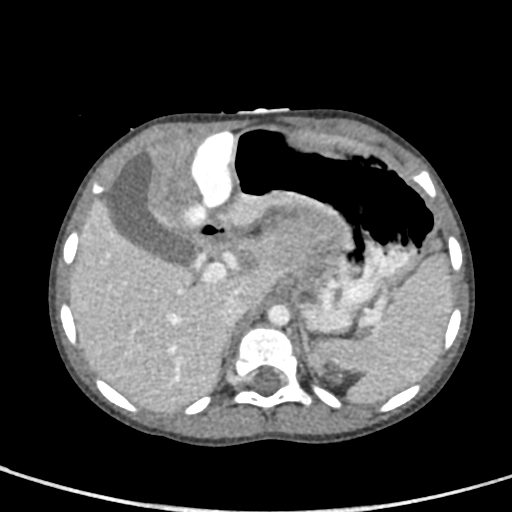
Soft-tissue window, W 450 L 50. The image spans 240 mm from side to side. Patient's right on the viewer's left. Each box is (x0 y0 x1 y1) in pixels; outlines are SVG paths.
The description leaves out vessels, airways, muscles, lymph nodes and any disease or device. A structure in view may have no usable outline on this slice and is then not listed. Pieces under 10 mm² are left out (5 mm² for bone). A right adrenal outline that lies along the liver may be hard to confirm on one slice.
Pediatric CT, axial slice, 3-year-old girl, with contrast.
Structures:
Spinal canal: outline M260 367H267L275 370L281 376L282 379L278 388L269 395H264L260 393L250 383V379L253 373Z. The liver is at outline M99 199L113 231L121 240L157 260L187 271L199 283L210 285L242 276L262 264L273 265L280 272V277L256 307L248 309L237 298L227 299L221 304L219 312L227 330L217 384L183 410L159 412L126 397L92 369L80 344L70 302V286L82 226L90 208Z; (150 204 177 227); outline M300 130L326 132L346 136L355 140L359 145L358 147H352L319 144L303 138L299 134Z. Gallbladder at outline M143 151L150 154L153 163L147 192L150 210L163 225L203 248L189 267L168 263L125 241L115 229L106 208V194L121 168L130 157Z. The spleen is at outline M432 254L448 257L452 278L451 309L437 361L420 380L376 403L348 402L346 396L367 372L321 362L315 352L316 340L368 338L379 326L396 293Z; (428 237 442 251). Stomach: outline M260 124L295 128L302 140L319 146L383 147L427 195L439 214V228L427 241L423 257L402 282L396 285L383 283L345 334L328 336L311 332L291 298L297 282L314 270L338 243L341 227L335 219L311 209L287 207L272 215L260 235L248 236L236 233L229 224L216 217V212L233 193L229 166L233 137L249 126Z. The pancreas is at outline M287 209H301L321 214L332 219L339 228V236L330 250L307 274L296 279L283 278L277 265L258 262L250 251L243 250L239 246L242 237L258 238L263 235L274 215Z. The duodenum is at outline M210 216L229 226L235 238V246L226 248L219 259L212 262H209L207 260L205 248L200 244L195 236L196 229Z. The small intestine is at outline M222 131L232 133L227 161L231 193L213 214L194 227L193 235L189 237L177 230L179 221L174 213L149 200L154 159L148 146L174 138Z. Right adrenal gland: (223 331 231 357). Left adrenal gland: (299 325 317 367). The skeleton is at (60 305 75 343); (63 233 78 263); (97 380 135 411); (185 397 209 414); outline M257 328L276 330L289 340L291 354L296 360L295 378L299 388L311 400L308 404L294 400L282 401L264 407L235 400L239 393L250 391L263 397H269L288 384L287 376L280 369L266 363L257 366L243 377L239 375L236 362L240 356V344L251 330Z; (314 387 340 407); (381 385 418 411); (413 171 435 196); (445 310 460 347); (448 237 461 269). Outer skin contour: outline M306 108L345 110L386 126L406 140L431 165L443 183L467 237L475 282L471 330L453 372L422 407L404 419L365 437L331 445L266 440L231 447H196L140 431L109 415L86 395L68 372L54 339L48 309V280L54 246L80 183L92 165L119 138L156 118L188 112Z.